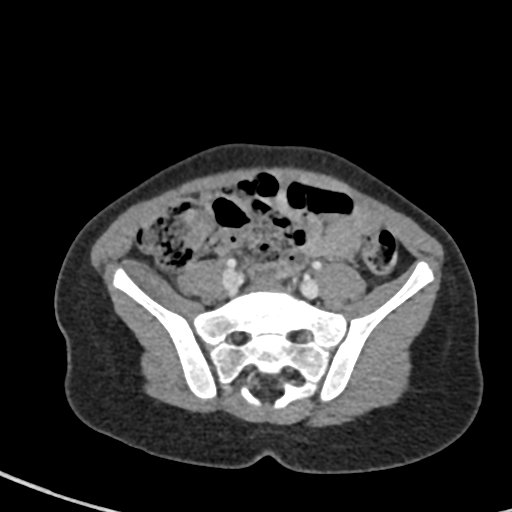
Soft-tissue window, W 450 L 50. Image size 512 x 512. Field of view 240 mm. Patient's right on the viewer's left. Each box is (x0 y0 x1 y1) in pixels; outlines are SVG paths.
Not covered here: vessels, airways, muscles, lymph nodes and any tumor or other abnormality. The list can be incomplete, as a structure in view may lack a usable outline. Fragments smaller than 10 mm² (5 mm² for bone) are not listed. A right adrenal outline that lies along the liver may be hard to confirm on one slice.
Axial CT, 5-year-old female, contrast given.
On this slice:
- Large bowel: outline M179 194L196 199L188 210L192 222L187 235L188 239L195 244L211 228L216 227L223 236L224 244L218 249L198 255L180 271L165 274L157 268L150 254L139 249L135 242V235L141 225L163 213Z; (358 228 398 277)
- Small bowel: outline M254 170L275 172L320 188L346 192L369 207L383 224L362 237L353 262L333 256L316 257L281 283L257 282L250 277L240 257L225 247L226 237L218 225L208 228L194 242L189 236L194 228L191 209L199 195Z
- Bone: outline M118 269L123 270L150 299L181 316L187 322L211 374L215 386V394L212 397L202 398L192 391L186 380L175 344L163 324L144 306L113 284L114 275Z; outline M252 292L285 293L319 310L340 314L346 323L340 340L323 349L328 353L327 361L323 373L314 383V390L283 407H275V404L284 395L285 385L298 388L308 381L298 368L283 365L276 372H268L248 363L224 383L211 355L218 345L205 341L194 324L200 314L216 310Z with a hole M300 328L310 329L314 341L291 347L285 334Z with a hole M235 329L249 332L252 339L242 346L226 344L223 341L225 334Z; (241 388 259 405); outline M419 262L427 264L432 272L433 279L392 309L376 324L365 339L344 388L331 399L323 400L321 392L324 382L334 356L348 334L351 321L374 312L393 297L408 280Z
- Body surface (skin): outline M234 142L312 146L338 154L427 213L455 242L467 265L476 294L483 389L474 419L452 443L409 466L371 475L312 476L272 461H261L231 471H216L158 460L96 431L73 411L65 392V348L54 305L58 275L72 242L97 213L156 172L198 151Z